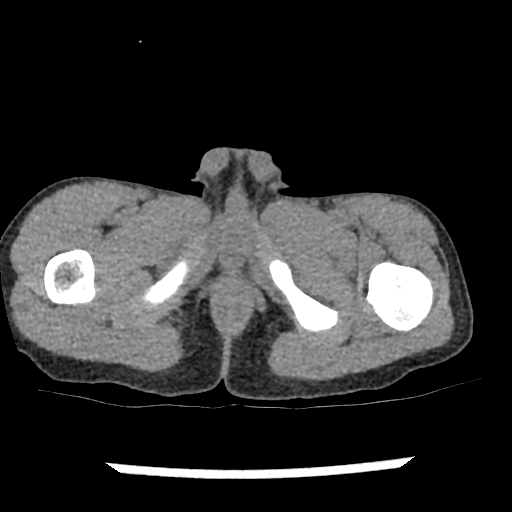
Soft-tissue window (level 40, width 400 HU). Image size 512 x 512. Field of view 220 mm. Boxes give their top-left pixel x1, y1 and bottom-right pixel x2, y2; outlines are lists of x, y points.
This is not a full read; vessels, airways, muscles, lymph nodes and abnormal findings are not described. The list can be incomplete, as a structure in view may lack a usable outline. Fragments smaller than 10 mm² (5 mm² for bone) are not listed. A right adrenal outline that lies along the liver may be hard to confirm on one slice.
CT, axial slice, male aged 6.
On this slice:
| Structure | Location |
|---|---|
| Right proximal femur | outline [74, 249, 86, 250, 93, 259, 95, 293, 88, 303, 67, 305, 53, 303, 44, 290, 44, 270, 52, 257] |
| Gonads (testes) | outline [216, 148, 225, 148, 228, 151, 229, 160, 227, 165, 222, 170, 214, 175, 207, 175, 202, 171, 202, 159, 207, 152]; outline [256, 152, 268, 155, 269, 162, 275, 168, 275, 174, 270, 179, 265, 181, 259, 181, 248, 167, 249, 155] |
| Rectum | x1=218 y1=289 x2=242 y2=309 |
| Left proximal femur | outline [385, 261, 416, 268, 426, 276, 430, 283, 429, 310, 412, 329, 397, 330, 390, 327, 376, 314, 366, 299, 370, 272, 376, 264] |
| Other bones | outline [180, 262, 185, 263, 186, 271, 181, 283, 177, 286, 175, 291, 160, 302, 154, 303, 145, 299, 145, 296, 150, 288, 161, 280]; outline [274, 260, 283, 262, 288, 267, 293, 284, 298, 289, 322, 305, 337, 312, 336, 322, 332, 326, 315, 331, 307, 329, 300, 324, 286, 295, 272, 278, 270, 264] |
| Skin surface | outline [214, 146, 247, 148, 268, 156, 283, 179, 281, 192, 286, 196, 305, 198, 383, 192, 410, 198, 428, 208, 447, 231, 465, 278, 473, 316, 466, 343, 448, 359, 415, 371, 381, 389, 301, 401, 256, 401, 218, 390, 183, 397, 162, 397, 118, 385, 68, 383, 39, 369, 20, 348, 1, 306, 4, 302, 0, 272, 1, 228, 41, 190, 62, 180, 82, 176, 125, 180, 199, 196, 203, 189, 196, 178, 202, 163, 200, 158] |